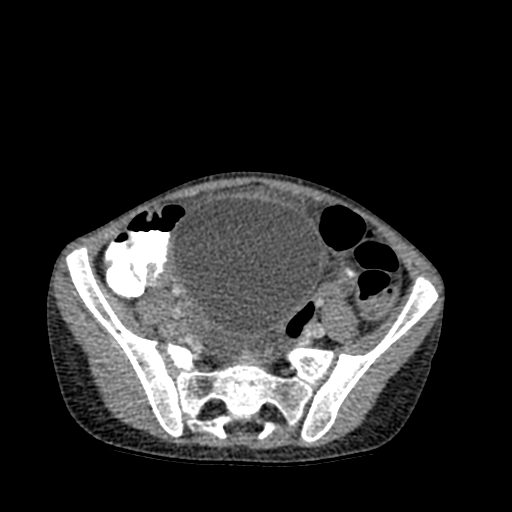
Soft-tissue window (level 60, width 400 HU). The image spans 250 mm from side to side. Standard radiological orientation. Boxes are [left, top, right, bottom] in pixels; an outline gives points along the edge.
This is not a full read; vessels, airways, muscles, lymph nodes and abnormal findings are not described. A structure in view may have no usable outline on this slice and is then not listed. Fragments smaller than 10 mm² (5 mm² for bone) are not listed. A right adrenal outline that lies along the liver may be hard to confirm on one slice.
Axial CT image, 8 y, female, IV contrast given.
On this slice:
Small intestine: outline 181,199 192,203 179,216 167,238 167,282 162,286 149,285 137,298 126,298 115,293 106,281 103,267 104,251 111,238 140,210; [343, 264, 357, 282]. Urinary bladder: outline 240,194 273,198 298,208 314,226 323,254 319,279 308,297 275,326 250,335 219,328 179,282 168,258 172,232 192,207 212,197. Large intestine: outline 311,298 315,300 317,309 317,321 315,328 307,337 295,345 290,347 279,346 276,343 274,331 291,318; outline 328,202 344,204 360,213 367,221 368,233 387,242 401,260 398,296 388,312 378,319 364,319 352,297 322,296 318,292 333,272 339,272 346,284 355,285 361,271 357,262 333,255 324,241 317,223 317,212 321,205. The bones are at outline 82,248 86,249 97,286 121,324 138,337 156,342 155,349 176,388 177,377 186,370 175,365 168,353 168,344 188,350 192,355 192,365 187,372 197,371 203,375 246,365 271,376 297,378 298,371 289,358 295,349 303,347 331,352 333,355 325,371 312,384 308,383 311,394 298,419 290,424 281,409 267,400 258,408 256,420 240,417 225,422 222,425 223,438 205,429 192,429 188,423 191,416 184,411 181,412 181,433 177,436 170,434 156,417 129,358 85,304 74,285 66,258 74,250 with a hole 210,397 223,399 228,414 203,422 195,415; [259, 423, 274, 438]; outline 419,277 433,286 437,294 435,301 370,364 344,398 330,427 317,439 305,440 302,437 302,430 312,402 337,365 339,355 342,353 354,356 365,355 374,349 398,319. The skin surface is at outline 232,171 279,173 320,184 390,226 422,252 438,272 444,289 444,307 433,361 408,419 380,447 355,457 302,466 180,463 133,455 107,445 87,433 67,409 52,363 46,320 50,277 60,253 79,236 133,212 185,182.